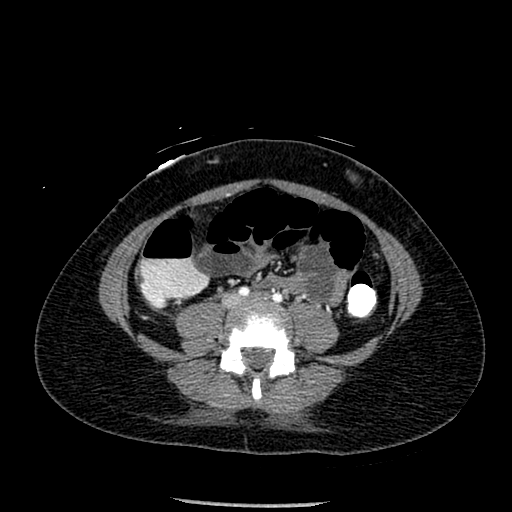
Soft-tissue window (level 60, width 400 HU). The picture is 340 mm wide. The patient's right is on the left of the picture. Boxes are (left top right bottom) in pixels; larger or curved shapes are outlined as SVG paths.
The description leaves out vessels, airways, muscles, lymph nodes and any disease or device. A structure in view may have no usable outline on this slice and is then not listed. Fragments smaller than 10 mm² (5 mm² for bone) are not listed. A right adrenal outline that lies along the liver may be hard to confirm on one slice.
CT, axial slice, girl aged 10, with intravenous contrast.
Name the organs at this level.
Small intestine and large intestine.
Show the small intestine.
Outline M259 186L277 188L313 200L325 208L346 210L362 220L367 234L365 249L359 263L347 276L339 304L318 303L285 288L260 285L270 273L287 276L294 272L295 254L288 248L248 278L211 276L198 263L196 248L214 214L234 196Z; 58.7 cm².
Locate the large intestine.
Outline M182 213L191 214L196 220L193 259L209 277V282L192 297L163 309H154L144 299L136 284V260L149 233L162 220Z; (346 270 377 319); 27.4 cm².
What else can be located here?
- Bones: outline M255 315L258 318L271 319L272 326L283 332L287 340V349L293 354V371L287 374L271 376L270 366L274 360L276 351L272 347L262 346H243L239 349L242 363L245 367L241 373L222 369L220 366L222 354L230 346L232 332L234 329L243 331L248 326V321Z; (252 379 261 399)
- Skin surface: outline M241 138L306 140L353 157L388 181L415 209L448 252L477 306L485 339V359L473 390L442 427L409 443L368 453L341 456L321 453L250 455L146 443L105 433L73 417L44 389L34 358L38 317L50 288L76 249L116 203L159 165L187 152Z